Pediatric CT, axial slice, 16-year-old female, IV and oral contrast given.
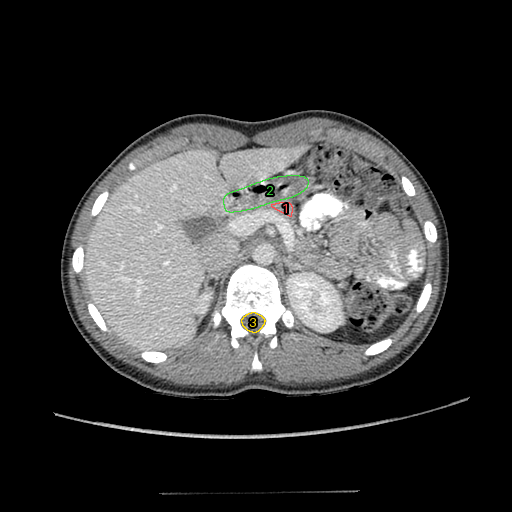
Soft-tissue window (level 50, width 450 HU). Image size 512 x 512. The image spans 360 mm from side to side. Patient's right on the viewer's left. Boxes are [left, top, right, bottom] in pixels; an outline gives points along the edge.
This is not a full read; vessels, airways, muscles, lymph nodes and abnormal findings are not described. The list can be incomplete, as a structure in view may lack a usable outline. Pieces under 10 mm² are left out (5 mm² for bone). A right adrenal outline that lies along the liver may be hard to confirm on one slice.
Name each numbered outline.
1: pancreas
2: stomach
3: spinal canal
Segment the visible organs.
Liver at outline 302,144 307,144 305,149 279,169 226,191 200,214 183,216 178,220 203,265 202,279 189,307 194,323 191,340 178,348 149,350 134,346 115,334 92,298 84,273 90,235 111,194 142,170 184,152 202,149 232,152; 103.8 cm². Gallbladder: [182, 213, 231, 241]; 4.8 cm². Right kidney at [191, 286, 214, 318]; 2.6 cm². The stomach is at outline 286,175 304,176 308,180 307,187 292,197 273,201 251,209 233,212 225,210 223,198 227,193 268,178; 9.4 cm². Spinal canal: [241, 312, 265, 332]. The pancreas is at [271, 202, 292, 216]; 1.1 cm². Left kidney at outline 299,271 310,271 320,275 328,280 338,291 345,320 336,330 329,333 314,331 307,327 294,313 287,296 286,278 289,274; 13.6 cm². Small intestine: outline 325,186 357,209 411,218 421,231 425,244 423,274 407,287 391,290 361,275 349,274 336,280 303,265 295,253 299,240 300,206 307,196; 45.6 cm². Large intestine: outline 321,141 333,142 386,168 399,184 407,200 407,211 396,212 387,201 383,201 375,209 357,207 334,193 330,181 314,175 301,163 309,150; outline 350,276 356,276 374,283 389,292 408,292 413,299 413,305 405,315 390,316 374,331 363,332 359,329 358,323 353,321 345,310 345,295 341,284; 33.1 cm². Bones: [72, 247, 84, 272]; outline 89,304 93,304 96,307 106,325 105,330 103,330 90,315 88,311; outline 106,191 108,196 102,208 97,214 93,215 91,210 94,202 99,195; [129, 164, 134, 169]; [142, 351, 166, 363]; [213, 312, 220, 326]; outline 244,265 265,268 275,276 280,288 280,302 291,312 294,320 289,327 280,316 275,322 275,333 266,335 260,333 266,319 260,313 250,311 240,318 240,325 247,333 235,339 238,344 235,348 231,344 232,327 221,311 226,304 230,278 237,269; [252, 355, 261, 369]; [270, 337, 277, 348]; outline 385,339 391,340 391,343 383,351 372,355 369,355 365,352 373,344; [401, 177, 415, 196]; outline 426,284 429,284 431,286 431,293 425,307 419,312 416,309 416,307; [424, 221, 436, 242]. Skin surface: outline 306,110 337,112 367,124 416,168 431,190 445,222 449,267 443,301 425,339 404,363 386,376 367,385 321,395 285,395 258,389 223,397 179,397 148,389 115,371 77,329 62,290 60,266 64,239 74,211 88,188 126,147 175,118 211,114 253,122.